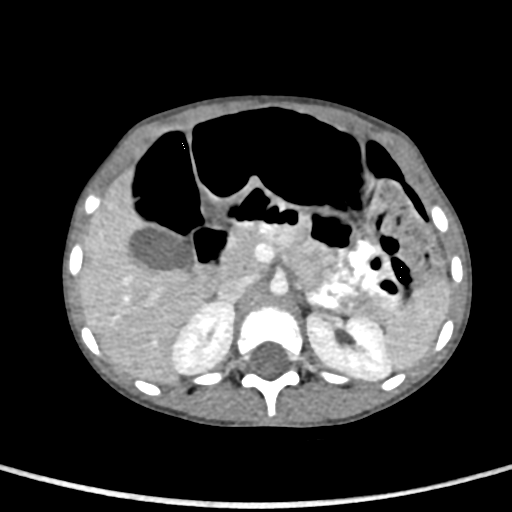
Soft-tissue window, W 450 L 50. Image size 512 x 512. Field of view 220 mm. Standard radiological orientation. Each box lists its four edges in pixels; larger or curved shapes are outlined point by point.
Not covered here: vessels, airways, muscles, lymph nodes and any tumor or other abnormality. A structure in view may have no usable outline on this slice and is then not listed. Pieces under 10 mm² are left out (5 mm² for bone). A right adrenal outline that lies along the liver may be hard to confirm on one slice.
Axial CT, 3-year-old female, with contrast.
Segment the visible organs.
- Spinal canal: left=249, top=341, right=288, bottom=379
- Liver: outline (127, 168) (131, 168) (128, 189) (132, 211) (141, 222) (125, 236) (125, 252) (144, 270) (160, 274) (189, 274) (193, 293) (204, 300) (179, 325) (169, 345) (169, 364) (180, 378) (176, 384) (146, 381) (118, 368) (100, 347) (82, 309) (79, 278) (90, 223) (108, 186); about 24.7 cm² on this slice
- Gallbladder: left=126, top=225, right=191, bottom=272; about 4.5 cm² on this slice
- Spleen: outline (430, 284) (444, 284) (449, 288) (450, 298) (445, 317) (435, 338) (419, 361) (412, 368) (399, 371) (394, 367) (392, 361) (386, 334) (387, 328) (410, 299) (421, 288); about 6.4 cm² on this slice
- Stomach: outline (262, 104) (278, 104) (309, 112) (359, 137) (364, 169) (360, 215) (293, 206) (274, 197) (257, 181) (225, 203) (216, 204) (206, 196) (194, 168) (189, 138) (192, 123) (214, 114); about 27.6 cm² on this slice
- Pancreas: left=229, top=233, right=273, bottom=277; outline (287, 247) (292, 247) (303, 252) (315, 263) (319, 273) (318, 280) (315, 285) (306, 289) (302, 287) (294, 272) (289, 257) (283, 253) (283, 250); about 3.9 cm² on this slice
- Duodenum: outline (209, 223) (223, 224) (232, 228) (235, 231) (235, 238) (227, 261) (227, 279) (216, 288) (210, 297) (204, 298) (197, 294) (193, 284) (191, 232) (198, 226); about 4.7 cm² on this slice
- Small intestine: outline (255, 183) (288, 206) (332, 210) (361, 219) (368, 235) (384, 253) (401, 293) (401, 308) (385, 327) (365, 313) (337, 315) (310, 306) (302, 292) (319, 283) (321, 272) (316, 261) (300, 248) (293, 245) (281, 248) (262, 233) (240, 233) (230, 225) (210, 219) (211, 204) (221, 206) (230, 203); about 21.0 cm² on this slice
- Large intestine: outline (182, 124) (186, 126) (193, 174) (209, 219) (193, 227) (186, 236) (138, 217) (130, 193) (134, 161) (162, 131); outline (367, 138) (375, 139) (389, 152) (420, 195) (447, 268) (447, 283) (424, 284) (404, 303) (388, 257) (368, 232) (363, 218) (366, 185) (364, 141); about 24.9 cm² on this slice
- Right kidney: outline (215, 300) (229, 301) (234, 309) (231, 344) (226, 356) (219, 364) (201, 373) (183, 375) (176, 372) (172, 364) (171, 352) (178, 332) (200, 306); about 6.5 cm² on this slice
- Left kidney: outline (313, 313) (322, 316) (332, 325) (335, 339) (341, 346) (352, 346) (356, 343) (345, 330) (350, 317) (363, 315) (374, 321) (381, 328) (385, 338) (391, 373) (383, 379) (367, 381) (344, 375) (323, 365) (314, 353) (306, 333) (306, 317); about 7.3 cm² on this slice
- Skeleton: left=70, top=247, right=81, bottom=272; left=82, top=330, right=97, bottom=351; left=86, top=197, right=98, bottom=211; left=138, top=382, right=157, bottom=394; left=198, top=374, right=219, bottom=383; left=238, top=307, right=301, bottom=356; outline (288, 372) (293, 372) (297, 376) (297, 380) (295, 383) (286, 385) (279, 391) (275, 400) (275, 408) (272, 412) (269, 411) (263, 394) (255, 387) (248, 387) (243, 382) (244, 378) (251, 374) (262, 379) (271, 381) (277, 379); left=326, top=374, right=343, bottom=383; left=384, top=376, right=402, bottom=389; left=432, top=209, right=447, bottom=228; left=438, top=323, right=452, bottom=347; left=452, top=259, right=461, bottom=279
- Outer skin contour: outline (233, 96) (291, 96) (323, 100) (353, 108) (392, 126) (415, 145) (459, 219) (471, 262) (471, 303) (461, 338) (445, 364) (426, 383) (376, 413) (341, 425) (295, 429) (216, 427) (195, 423) (160, 413) (119, 393) (94, 370) (76, 342) (64, 303) (62, 260) (72, 213) (88, 179) (118, 141) (143, 120) (186, 104)